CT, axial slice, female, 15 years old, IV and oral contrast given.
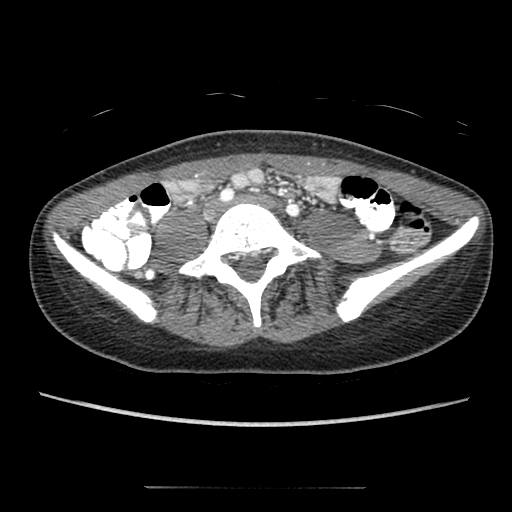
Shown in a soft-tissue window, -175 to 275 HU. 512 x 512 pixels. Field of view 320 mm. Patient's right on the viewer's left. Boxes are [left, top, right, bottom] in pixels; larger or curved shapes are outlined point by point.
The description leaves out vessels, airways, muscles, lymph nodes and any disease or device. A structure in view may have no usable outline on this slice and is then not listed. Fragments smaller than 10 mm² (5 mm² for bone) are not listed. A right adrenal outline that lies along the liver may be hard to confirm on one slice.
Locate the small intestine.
Outline 254,167 261,168 264,171 265,181 263,183 255,182 243,187 234,188 227,181 223,181 200,198 180,205 177,205 174,202 170,191 164,182 165,178 175,176 201,179 226,179 238,173 246,172; outline 346,174 375,178 393,195 395,216 388,228 381,231 368,229 359,221 353,207 341,203 330,203 292,179 302,175 340,176.
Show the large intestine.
Outline 156,180 164,185 171,198 171,205 150,230 151,246 146,265 155,271 156,276 143,281 98,263 86,251 81,236 83,229 95,217; outline 401,202 420,208 427,213 432,224 431,238 425,246 419,249 407,253 395,254 390,248 390,241 398,223 397,212.
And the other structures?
- Bones: outline 55,235 121,282 145,294 155,311 153,319 150,321 141,319 125,304 79,272 67,260 56,245 54,240; outline 238,204 258,205 271,215 287,235 318,254 291,263 269,281 261,294 259,326 254,324 248,301 235,287 220,282 214,275 205,273 195,276 180,271 184,264 206,249 220,218 with a hole 269,246 275,247 278,252 255,283 241,279 220,259 224,253 255,251; outline 473,217 477,219 477,227 472,236 459,248 420,265 395,280 374,297 359,315 353,319 346,321 339,315 337,307 345,299 346,292 357,279 389,270 423,254 448,238
- Skin surface: outline 241,129 297,130 350,140 419,164 474,191 485,203 491,217 493,255 485,296 465,328 442,345 410,360 355,373 330,375 151,373 93,355 57,330 38,305 29,271 32,230 44,206 65,188 128,158 190,136